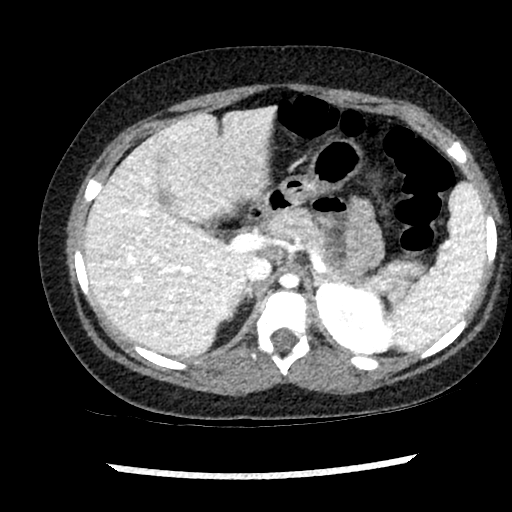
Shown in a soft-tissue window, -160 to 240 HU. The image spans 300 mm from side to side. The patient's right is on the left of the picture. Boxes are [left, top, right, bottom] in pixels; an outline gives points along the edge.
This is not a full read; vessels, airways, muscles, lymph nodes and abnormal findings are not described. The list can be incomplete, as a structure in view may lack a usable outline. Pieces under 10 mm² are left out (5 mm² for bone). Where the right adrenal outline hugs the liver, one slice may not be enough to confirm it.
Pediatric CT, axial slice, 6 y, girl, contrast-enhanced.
On this slice:
| Structure | Location |
|---|---|
| Spinal canal | [270, 329, 297, 351] |
| Liver | outline 270,105 275,109 269,125 272,166 269,186 251,203 197,221 204,231 227,246 255,254 247,261 243,289 233,303 219,309 213,340 204,351 182,356 156,351 138,343 108,318 90,285 84,234 92,206 121,162 160,131 201,114 212,115 218,125 227,112 256,110 |
| Spleen | outline 461,180 468,180 475,187 483,213 486,262 481,283 469,309 453,328 423,347 396,351 395,332 384,312 403,299 411,285 438,259 441,244 450,235 447,224 451,215 449,197 |
| Stomach | outline 332,138 346,138 356,142 364,157 383,171 387,180 386,184 381,189 369,189 361,186 354,177 351,177 332,192 305,200 294,199 285,190 284,180 292,175 304,174 318,148 |
| Pancreas | outline 297,207 303,207 311,213 313,219 325,237 324,249 321,256 307,245 291,243 285,239 267,236 263,233 262,230 264,225 277,212; outline 397,259 416,260 427,266 427,269 409,285 402,298 392,303 377,292 359,286 359,284 371,278 385,265 |
| Duodenum | outline 280,183 286,194 299,204 293,207 279,209 267,218 255,219 250,217 248,215 249,208 263,197 269,190 |
| Small intestine | outline 350,192 365,196 372,202 373,214 382,229 385,248 381,262 356,284 341,283 328,277 325,257 327,240 311,207 314,199 330,195 343,196 |
| Large intestine | outline 298,93 312,94 342,108 359,110 383,127 407,125 450,161 456,177 442,200 441,214 435,223 437,237 425,252 409,253 397,246 400,224 393,210 400,179 375,141 347,137 337,129 318,138 305,139 288,133 278,124 278,102 |
| Right adrenal gland | [240, 285, 252, 303] |
| Left adrenal gland | [312, 272, 327, 287] |
| Right kidney | [219, 305, 236, 320] |
| Left kidney | outline 326,282 361,288 376,294 383,315 393,332 394,342 388,350 380,353 357,352 341,345 329,334 316,301 319,286 |
| Bones | outline 76,252 80,253 84,262 88,279 88,289 86,293 82,289 77,278 74,263 74,257; [85, 180, 101, 200]; outline 137,346 153,351 161,356 177,361 185,366 180,369 173,369 155,364 140,355 136,350; [251, 353, 255, 359]; outline 281,291 298,294 304,299 306,306 305,327 301,335 306,337 308,344 308,350 289,366 285,374 281,372 272,358 276,356 283,360 291,355 294,346 300,338 290,328 285,326 279,327 269,335 273,349 271,352 268,352 259,346 257,325 262,314 263,302 272,294; [351, 355, 377, 370]; outline 462,320 465,323 463,329 450,343 440,350 430,355 422,357 422,354 428,348 431,347 440,338 453,329; [447, 142, 465, 162]; [485, 217, 496, 260] |
| Skin surface | outline 278,45 336,46 390,58 432,79 465,110 489,153 510,213 510,297 497,337 482,360 456,385 430,401 396,411 281,421 204,421 145,411 102,385 76,357 54,320 44,292 38,258 40,215 48,186 62,157 89,116 113,91 134,76 172,58 201,50 |